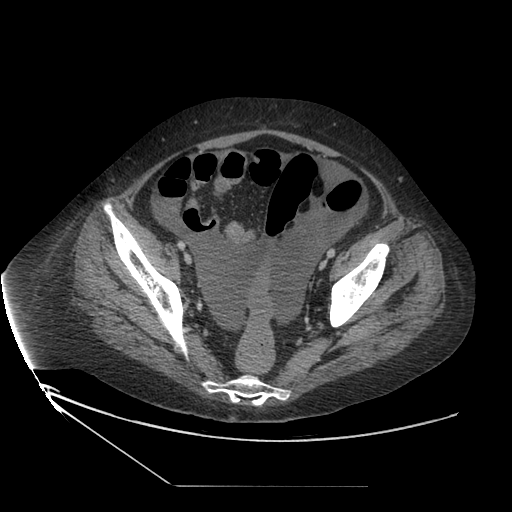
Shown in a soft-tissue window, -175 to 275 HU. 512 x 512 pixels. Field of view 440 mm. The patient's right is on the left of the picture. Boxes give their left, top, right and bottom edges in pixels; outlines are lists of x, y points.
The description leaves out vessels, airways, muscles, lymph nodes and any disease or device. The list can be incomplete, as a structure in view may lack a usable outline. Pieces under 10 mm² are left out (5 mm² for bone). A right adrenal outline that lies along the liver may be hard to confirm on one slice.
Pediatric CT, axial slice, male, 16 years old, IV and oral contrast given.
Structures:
Small intestine at outline (190, 196) (195, 197) (199, 207) (200, 216) (203, 219) (216, 212) (219, 216) (220, 226) (224, 228) (229, 221) (234, 218) (243, 227) (255, 229) (255, 237) (247, 243) (235, 244) (216, 229) (210, 229) (208, 231) (199, 233) (193, 233) (189, 231) (183, 225) (180, 219) (180, 213); outline (261, 147) (274, 148) (281, 152) (284, 157) (281, 169) (267, 189) (257, 187) (246, 177) (218, 196) (214, 194) (210, 185) (197, 191) (191, 190) (196, 154) (211, 151) (219, 157) (231, 149) (239, 150) (247, 157) (254, 149). Large intestine: outline (182, 156) (189, 156) (191, 159) (188, 190) (183, 200) (178, 203) (173, 210) (170, 210) (156, 199) (154, 191) (155, 183) (163, 171) (175, 159); outline (265, 260) (269, 260) (269, 266) (266, 277) (267, 295) (272, 305) (272, 311) (269, 317) (251, 315) (249, 307) (250, 296) (252, 294) (254, 285) (260, 274); outline (298, 153) (309, 155) (317, 165) (317, 172) (310, 195) (299, 207) (296, 217) (285, 229) (274, 237) (269, 237) (265, 230) (265, 214) (270, 193) (290, 159); outline (348, 180) (356, 180) (361, 184) (360, 194) (356, 203) (350, 209) (343, 212) (333, 212) (325, 209) (321, 204) (322, 200) (335, 186). The rectum is at outline (251, 319) (267, 322) (273, 335) (275, 348) (274, 362) (270, 369) (261, 374) (245, 373) (239, 370) (235, 363) (238, 344) (247, 322). Skeleton: outline (106, 204) (111, 206) (115, 216) (134, 238) (150, 264) (178, 288) (183, 306) (181, 326) (184, 329) (182, 335) (186, 353) (176, 344) (160, 321) (149, 298) (129, 274) (120, 259) (114, 242) (111, 221) (104, 209); outline (242, 376) (252, 376) (267, 387) (273, 389) (279, 388) (282, 390) (286, 390) (289, 394) (285, 399) (279, 399) (270, 396) (260, 405) (255, 405) (252, 402) (255, 398) (254, 397) (245, 397) (238, 395) (237, 397) (239, 400) (235, 402) (232, 401) (228, 394) (224, 391) (210, 392) (203, 385) (203, 383) (207, 381) (216, 384) (226, 384) with a hole (236, 385) (247, 385) (255, 387) (260, 385) (262, 387) (259, 392) (254, 394) (248, 394) (237, 391) (235, 389); outline (378, 243) (386, 244) (389, 249) (385, 258) (382, 275) (375, 289) (347, 321) (339, 326) (333, 326) (330, 322) (331, 290) (333, 285) (357, 266) (373, 246). Outer skin contour: outline (230, 97) (289, 98) (328, 106) (362, 124) (397, 157) (461, 240) (475, 271) (475, 305) (471, 325) (460, 345) (444, 361) (385, 395) (325, 415) (256, 425) (215, 423) (179, 415) (133, 399) (80, 371) (35, 371) (28, 365) (2, 301) (1, 272) (35, 234) (148, 131) (186, 108).